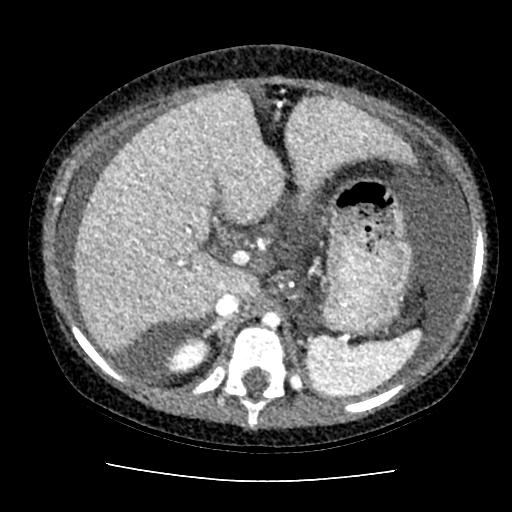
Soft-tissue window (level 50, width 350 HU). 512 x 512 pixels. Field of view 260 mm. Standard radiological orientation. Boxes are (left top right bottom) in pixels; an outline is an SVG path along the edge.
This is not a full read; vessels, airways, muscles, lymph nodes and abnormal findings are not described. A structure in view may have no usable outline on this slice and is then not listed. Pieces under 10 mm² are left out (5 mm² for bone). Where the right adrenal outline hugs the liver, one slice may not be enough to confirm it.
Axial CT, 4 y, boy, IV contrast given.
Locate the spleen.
Outline M411 329H419L422 333L415 350L399 370L376 388L350 397L327 398L318 395L310 387L305 360L308 344L315 336L329 334L345 344L355 346L369 340H389Z.
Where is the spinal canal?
At (245 372 265 390).
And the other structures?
Liver: outline M223 89H241L249 94L261 141L278 155L284 172V185L272 212L254 225L238 224L223 213L215 212L209 223L210 235L200 246L219 263L240 266L251 272L257 279L259 290L248 300L224 291L207 317L191 322L158 323L122 354L109 355L90 337L74 286L75 238L82 212L103 171L144 125L166 110Z; outline M309 95H326L350 102L390 125L411 147L419 169L384 158L347 163L325 180L309 211L297 216L293 209L295 177L284 145V128L296 103Z
Right kidney: outline M194 337L201 338L207 343L209 347L208 354L199 365L189 371L182 373L171 372L169 370L168 364L172 351L182 341Z
Right adrenal gland: (202 316 228 343)
Stomach: outline M355 176L380 178L393 187L403 212L412 257L409 285L398 314L384 330L365 335L333 331L324 326L320 318L328 281L321 217L338 187L345 179Z
Bones: (53 197 61 206); outline M75 327L89 342L98 355L119 376V379L109 374L87 354L74 334L73 328Z; (195 367 224 393); outline M248 328L266 329L273 332L279 341L282 351L281 363L285 372L282 381L283 394L280 396L272 398L264 396V391L271 383V375L258 365L251 366L243 371L240 378L246 391L243 395L228 393L225 389L236 339L243 330Z; (243 400 264 424); (291 376 301 387); outline M398 386L401 387L397 392L379 405L357 412L349 411L346 409V407L350 404L375 397Z; outline M479 231L481 233L483 243V259L479 278L474 286L473 267L475 259V247Z
Skin surface: outline M251 44H285L343 56L385 74L423 97L453 123L474 151L487 178L495 207L499 245L495 289L477 345L458 381L439 402L415 415L382 429L333 443L289 448L217 445L162 433L103 409L82 396L62 372L46 338L32 290L28 263L32 199L46 160L69 127L105 96L151 70L195 54Z